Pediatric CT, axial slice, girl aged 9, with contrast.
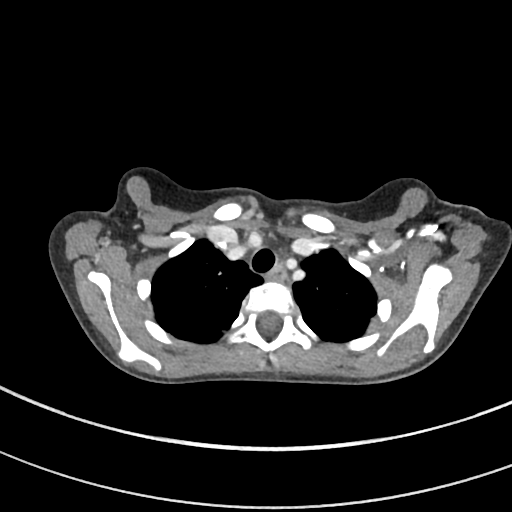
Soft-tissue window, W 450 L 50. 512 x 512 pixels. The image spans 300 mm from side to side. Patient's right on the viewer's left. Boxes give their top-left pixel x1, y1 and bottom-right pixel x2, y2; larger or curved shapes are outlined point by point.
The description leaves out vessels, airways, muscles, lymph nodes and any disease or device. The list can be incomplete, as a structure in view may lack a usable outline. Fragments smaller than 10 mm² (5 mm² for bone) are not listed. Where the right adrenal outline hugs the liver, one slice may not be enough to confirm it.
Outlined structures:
- Right lung: outline [202, 239, 230, 261, 241, 260, 252, 271, 253, 261, 258, 268, 265, 270, 258, 272, 262, 281, 245, 294, 237, 316, 228, 328, 208, 343, 182, 339, 167, 331, 157, 320, 152, 302, 152, 280, 158, 269]
- Spinal canal: x1=256 y1=311 x2=282 y2=337
- Esophagus: x1=266 y1=263 x2=287 y2=281
- Left lung: outline [327, 249, 335, 250, 362, 275, 376, 295, 375, 313, 363, 333, 347, 341, 322, 339, 306, 323, 294, 298, 294, 283, 306, 276, 302, 262]
- Bones: outline [91, 271, 103, 273, 108, 277, 110, 281, 111, 303, 119, 326, 131, 342, 140, 350, 155, 358, 159, 362, 160, 368, 158, 370, 142, 359, 127, 361, 120, 357, 120, 336, 112, 321, 102, 290, 97, 284, 88, 278, 88, 274]; x1=137 y1=279 x2=150 y2=299; outline [146, 320, 149, 320, 158, 325, 163, 330, 170, 343, 164, 343, 156, 339, 147, 330, 145, 326]; x1=168 y1=237 x2=194 y2=256; x1=214 y1=203 x2=240 y2=220; outline [268, 282, 279, 283, 284, 286, 289, 291, 293, 305, 289, 306, 290, 311, 288, 313, 280, 313, 273, 309, 256, 311, 254, 313, 256, 315, 256, 331, 269, 344, 282, 330, 284, 317, 288, 315, 291, 317, 294, 327, 310, 341, 310, 346, 307, 349, 299, 343, 290, 341, 273, 350, 265, 351, 247, 341, 235, 342, 230, 340, 230, 337, 247, 323, 250, 314, 253, 312, 245, 308, 250, 291]; x1=232 y1=312 x2=244 y2=327; x1=297 y1=316 x2=315 y2=338; x1=302 y1=214 x2=333 y2=232; x1=348 y1=258 x2=370 y2=276; outline [374, 333, 377, 333, 379, 335, 377, 339, 365, 349, 353, 350, 349, 347, 349, 344, 353, 340]; outline [432, 265, 446, 268, 451, 273, 451, 279, 442, 286, 438, 292, 438, 320, 433, 338, 433, 348, 428, 352, 424, 351, 424, 347, 428, 340, 428, 332, 423, 324, 417, 323, 394, 338, 385, 351, 381, 355, 378, 355, 377, 351, 390, 339, 393, 333, 411, 313, 423, 275]; x1=378 y1=299 x2=391 y2=321
- Skin surface: outline [143, 167, 157, 170, 190, 188, 241, 187, 276, 198, 332, 201, 354, 200, 390, 181, 413, 179, 445, 200, 471, 206, 510, 224, 510, 254, 448, 348, 431, 364, 406, 377, 371, 385, 146, 381, 115, 366, 91, 342, 62, 291, 49, 253, 52, 231, 64, 217, 74, 212, 107, 207, 123, 177, 131, 170]